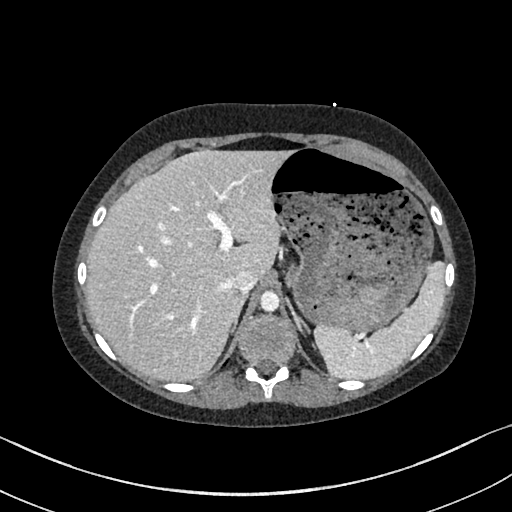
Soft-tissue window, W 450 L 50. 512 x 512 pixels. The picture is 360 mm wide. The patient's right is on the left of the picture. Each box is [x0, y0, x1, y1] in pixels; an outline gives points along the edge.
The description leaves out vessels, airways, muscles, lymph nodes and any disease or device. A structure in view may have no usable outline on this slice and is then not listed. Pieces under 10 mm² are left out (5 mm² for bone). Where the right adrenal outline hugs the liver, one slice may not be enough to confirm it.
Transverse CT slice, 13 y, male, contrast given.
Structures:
- Liver: outline 198,151 289,151 274,169 267,186 269,206 280,234 273,262 263,274 239,270 233,275 230,285 239,291 239,298 227,336 213,365 203,374 187,379 152,377 125,361 99,330 88,298 89,256 105,216 125,192 172,160
- Right adrenal gland: outline 243,298 245,298 245,300 239,312 234,330 232,332 231,329 236,316 237,306
- Spinal canal: [256, 359, 276, 374]
- Stomach: outline 305,147 330,152 397,179 415,196 429,219 433,244 421,284 408,305 385,326 353,331 340,325 314,323 295,300 293,284 300,268 300,258 274,214 270,182 281,163 291,153
- Left adrenal gland: outline 284,297 287,297 289,299 292,308 297,316 307,325 309,333 304,328 303,330 305,335 300,331
- Pancreas: [285, 263, 296, 286]
- Spleen: outline 438,261 445,265 445,291 441,309 434,326 421,338 408,358 397,368 366,379 331,374 315,340 316,326 341,328 356,341 364,341 377,330 388,327 417,299 428,268
- Bones: [78, 263, 86, 283]; [93, 207, 105, 225]; [96, 334, 115, 358]; [165, 383, 192, 392]; outline 284,366 287,369 288,375 285,379 278,381 274,384 271,389 271,395 269,397 266,397 262,386 258,382 251,381 246,377 246,370 248,368 252,368 260,378 264,380 269,380 276,375 277,371 280,368; [339, 380, 363, 390]; [412, 334, 432, 358]; [430, 206, 441, 224]; [445, 264, 453, 285]
- Skin surface: outline 226,102 319,104 359,110 393,125 421,150 461,212 475,261 475,291 467,329 457,353 440,373 386,403 352,415 285,427 228,427 179,421 134,407 103,388 73,358 56,323 52,281 58,246 74,208 107,161 140,128 176,110